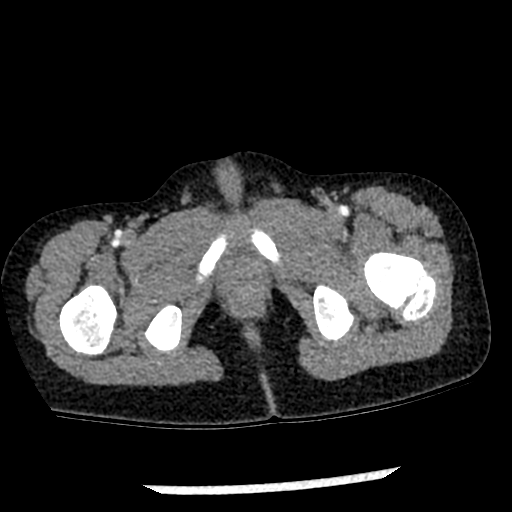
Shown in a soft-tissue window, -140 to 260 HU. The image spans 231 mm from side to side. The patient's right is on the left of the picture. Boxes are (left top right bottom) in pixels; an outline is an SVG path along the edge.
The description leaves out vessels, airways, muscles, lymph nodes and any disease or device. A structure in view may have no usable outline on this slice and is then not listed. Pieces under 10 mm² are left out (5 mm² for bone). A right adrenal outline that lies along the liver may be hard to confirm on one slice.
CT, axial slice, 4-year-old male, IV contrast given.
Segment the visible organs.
- Upper right femur: outline M90 286L101 287L107 293L116 312L107 344L99 353H85L74 349L64 337L60 327V315L65 304Z
- Upper left femur: outline M379 252L411 258L420 263L425 273L433 279L432 303L424 315L414 320H406L402 316L404 308L402 305L399 307L389 305L373 292L366 278L365 264L372 255Z
- Remaining bones: (145 305 182 350); outline M221 236L224 237L226 242L224 249L211 271L204 275L199 270L202 258L212 243Z; outline M255 230L261 231L266 234L274 243L278 253L277 261H273L267 258L256 247L252 241V235Z; (313 285 353 340)
- Body surface (skin): outline M237 152L266 154L317 174L407 173L424 178L444 191L469 227L481 269L490 319L489 347L481 365L456 383L395 403L328 418L271 421L239 427L162 425L87 417L63 412L51 405L24 362L1 302V262L12 246L26 229L50 213L85 204L137 200L153 192L184 166Z